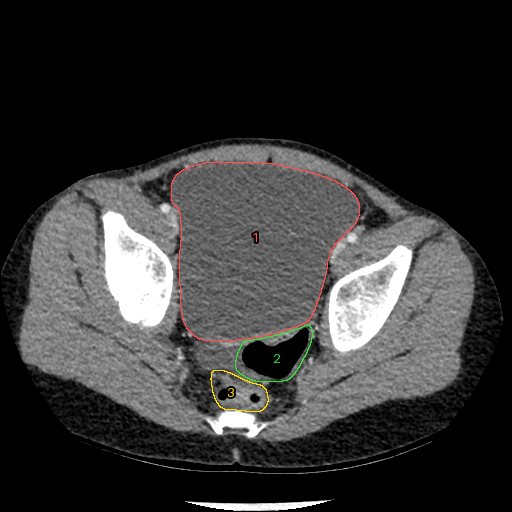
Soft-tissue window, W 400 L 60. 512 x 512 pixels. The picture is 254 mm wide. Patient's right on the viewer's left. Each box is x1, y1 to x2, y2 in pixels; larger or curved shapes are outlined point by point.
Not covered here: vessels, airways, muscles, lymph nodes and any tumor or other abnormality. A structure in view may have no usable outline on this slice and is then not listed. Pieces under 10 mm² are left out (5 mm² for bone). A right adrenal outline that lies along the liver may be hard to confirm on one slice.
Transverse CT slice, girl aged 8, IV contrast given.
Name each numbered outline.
1: urinary bladder
2: large intestine
3: rectum
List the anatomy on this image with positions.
[{"structure": "urinary bladder", "location": ["outline [216, 161, 265, 162, 305, 170, 335, 180, 357, 198, 358, 218, 332, 248, 319, 298, 305, 323, 268, 335, 236, 340, 203, 340, 186, 328, 180, 306, 180, 213, 171, 200, 171, 183, 175, 175, 185, 168]"]},
{"structure": "rectum", "location": ["x1=210 y1=370 x2=268 y2=411"]},
{"structure": "large intestine", "location": ["outline [307, 324, 312, 330, 311, 342, 299, 367, 289, 379, 255, 381, 236, 370, 236, 355, 243, 341, 280, 334]"]},
{"structure": "bones", "location": ["outline [109, 211, 120, 214, 132, 230, 154, 243, 171, 264, 173, 277, 169, 303, 163, 317, 155, 325, 145, 326, 141, 321, 135, 323, 125, 319, 108, 288, 102, 218]", "outline [226, 411, 239, 411, 250, 414, 254, 418, 253, 422, 259, 428, 262, 424, 265, 425, 254, 436, 247, 435, 249, 429, 246, 426, 231, 427, 225, 425, 221, 429, 221, 433, 216, 433, 208, 419, 211, 421, 216, 421, 222, 413]", "outline [399, 245, 411, 251, 411, 258, 396, 302, 378, 331, 363, 345, 340, 351, 334, 346, 329, 329, 328, 308, 332, 288, 350, 272, 378, 262]"]},
{"structure": "skin surface", "location": ["outline [237, 137, 287, 139, 325, 150, 439, 216, 478, 253, 499, 297, 499, 331, 469, 395, 438, 431, 400, 449, 336, 465, 298, 469, 197, 465, 140, 457, 85, 439, 73, 432, 44, 398, 18, 349, 1, 300, 1, 261, 28, 218, 48, 199, 87, 176, 139, 164, 195, 144]"]}]